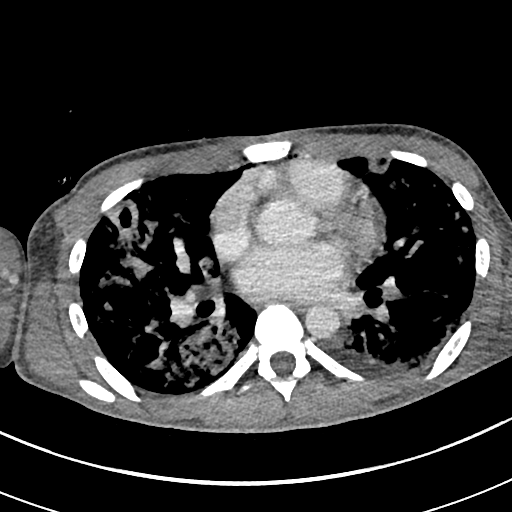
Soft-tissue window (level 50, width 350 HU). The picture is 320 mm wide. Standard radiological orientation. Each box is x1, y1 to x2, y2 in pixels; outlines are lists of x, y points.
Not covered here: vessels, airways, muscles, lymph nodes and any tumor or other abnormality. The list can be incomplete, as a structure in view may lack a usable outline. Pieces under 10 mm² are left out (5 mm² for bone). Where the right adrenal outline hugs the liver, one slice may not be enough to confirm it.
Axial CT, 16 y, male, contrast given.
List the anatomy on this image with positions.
| Organ or tissue | Where |
|---|---|
| Spinal canal | x1=271 y1=351 x2=293 y2=374 |
| Right lung | outline [238, 169, 240, 175, 218, 197, 208, 216, 206, 236, 213, 247, 213, 254, 196, 259, 202, 281, 192, 283, 182, 293, 172, 293, 165, 288, 171, 311, 168, 320, 182, 331, 176, 344, 177, 357, 166, 355, 171, 341, 157, 330, 161, 323, 158, 319, 152, 318, 143, 327, 145, 334, 161, 341, 157, 356, 147, 366, 161, 372, 168, 382, 182, 379, 186, 390, 161, 393, 142, 387, 126, 378, 109, 361, 88, 325, 80, 294, 80, 270, 88, 240, 99, 222, 107, 219, 117, 231, 109, 246, 121, 252, 119, 264, 128, 274, 107, 272, 108, 276, 103, 275, 97, 285, 102, 289, 113, 284, 131, 287, 133, 282, 140, 282, 155, 267, 143, 260, 139, 253, 152, 243, 158, 222, 141, 219, 138, 206, 129, 194, 157, 178] with a hole [175, 235, 186, 243, 192, 264, 189, 274, 181, 274, 175, 267, 171, 241]; x1=196 y1=301 x2=213 y2=317; x1=198 y1=377 x2=209 y2=386; outline [232, 297, 236, 298, 255, 313, 253, 333, 242, 348, 239, 346, 240, 335, 237, 329, 230, 323, 230, 320, 226, 316, 226, 301, 227, 299] |
| Left lung | outline [354, 157, 364, 158, 368, 169, 379, 174, 384, 173, 393, 160, 433, 172, 451, 190, 469, 216, 475, 235, 475, 279, 468, 306, 435, 345, 408, 360, 387, 362, 353, 346, 353, 321, 368, 315, 379, 322, 386, 322, 389, 314, 385, 303, 400, 295, 391, 275, 379, 287, 382, 302, 369, 307, 356, 282, 358, 276, 386, 252, 387, 234, 386, 215, 370, 188, 340, 165, 343, 160] |
| Heart | outline [298, 159, 333, 164, 372, 193, 384, 220, 381, 245, 352, 281, 338, 291, 307, 297, 249, 293, 231, 280, 220, 263, 211, 231, 212, 212, 245, 171] |
| Esophagus | x1=271 y1=298 x2=296 y2=306 |
| Bones | x1=69 y1=240 x2=85 y2=272; x1=69 y1=304 x2=87 y2=337; outline [82, 380, 93, 382, 110, 392, 114, 396, 113, 401, 99, 399, 89, 394, 80, 384, 80, 381]; outline [96, 357, 103, 358, 127, 380, 132, 387, 133, 392, 139, 399, 138, 401, 129, 399, 122, 395, 104, 379, 96, 366]; outline [137, 180, 140, 180, 140, 183, 137, 187, 129, 191, 107, 209, 102, 209, 102, 204, 104, 200, 113, 191, 130, 182]; outline [277, 304, 285, 306, 298, 320, 303, 332, 299, 340, 302, 343, 309, 340, 361, 379, 337, 376, 309, 354, 306, 348, 305, 358, 310, 369, 301, 377, 295, 376, 294, 355, 289, 351, 279, 350, 269, 358, 275, 377, 268, 380, 259, 374, 257, 356, 229, 389, 204, 395, 202, 392, 223, 376, 251, 345, 256, 347, 261, 345, 255, 334, 256, 322, 268, 306]; x1=244 y1=141 x2=289 y2=161; outline [291, 379, 295, 380, 295, 384, 291, 391, 290, 398, 287, 401, 284, 396, 274, 387, 272, 382, 289, 381]; outline [393, 151, 416, 154, 422, 157, 426, 163, 425, 165, 418, 165, 403, 159, 399, 159, 392, 155, 391, 153]; outline [466, 322, 469, 322, 470, 324, 470, 331, 463, 347, 445, 369, 437, 375, 428, 379, 427, 377, 431, 372, 438, 355, 450, 338]; outline [456, 183, 462, 185, 471, 196, 473, 206, 470, 209, 466, 209, 463, 207, 454, 195, 452, 188]; x1=476 y1=239 x2=489 y2=276 |
| Skin surface | outline [374, 122, 419, 126, 455, 143, 478, 166, 510, 213, 510, 359, 388, 413, 332, 427, 267, 434, 196, 433, 115, 419, 38, 389, 13, 370, 1, 367, 1, 228, 16, 236, 24, 236, 52, 203, 100, 162, 128, 150, 192, 138, 268, 134, 298, 128] |